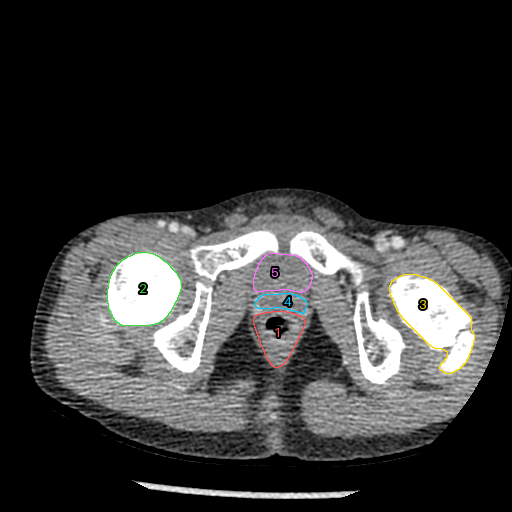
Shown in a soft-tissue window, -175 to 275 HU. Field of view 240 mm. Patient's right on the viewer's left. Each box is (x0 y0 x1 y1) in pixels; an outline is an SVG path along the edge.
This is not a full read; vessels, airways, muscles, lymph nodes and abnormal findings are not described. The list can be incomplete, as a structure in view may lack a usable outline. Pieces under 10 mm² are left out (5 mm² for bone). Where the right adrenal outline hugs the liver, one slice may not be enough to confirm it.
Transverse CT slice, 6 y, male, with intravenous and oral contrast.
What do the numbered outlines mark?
1: rectum
2: right proximal femur
3: left proximal femur
4: prostate
5: urinary bladder
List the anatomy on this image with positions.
Right proximal femur: outline M136 252H149L159 256L170 265L181 280V289L171 311L163 320L151 325H121L114 320L108 309L107 288L110 275L122 259Z
Urinary bladder: outline M268 253L289 254L300 257L307 264L312 274L309 287L302 292L288 289L254 290L253 278L256 268L261 259Z
Rectum: outline M272 311L291 312L303 317L305 320L303 329L291 353L286 361L278 367L272 366L268 361L253 324V317L255 315Z
Prostate: outline M280 293H291L303 298L306 301L305 311L301 313L279 307L259 309L255 306V301L261 295Z
Left proximal femur: outline M403 274H416L434 281L470 316L474 334L473 345L466 362L459 369L451 373L440 370L439 366L447 352L429 345L397 311L389 285Z
Other bones: outline M197 282L211 288L212 303L203 338L199 365L191 372H183L173 367L153 344V335L160 328L173 322L191 309L196 296Z; outline M255 231H268L273 234L277 241V251L267 250L245 265L230 270L223 269L213 280L200 275L196 271L191 250L199 246L228 242Z; outline M303 231H311L319 234L337 251L354 263L361 271V280L357 284L355 281V275L346 267H340L332 274H324L314 268L301 256L291 253V240Z; outline M362 292L367 293L372 319L376 322L380 319L385 320L398 331L405 346L400 353V364L397 373L386 379L385 383L370 381L364 376L360 367L353 316L358 294Z
Skin surface: outline M271 188H299L327 194L378 220L464 230L485 239L510 259V302L490 357L465 402L435 437L408 451L348 461L194 457L156 449L117 435L59 403L40 387L30 361L32 323L46 274L67 242L85 229L116 216L200 208L247 192Z